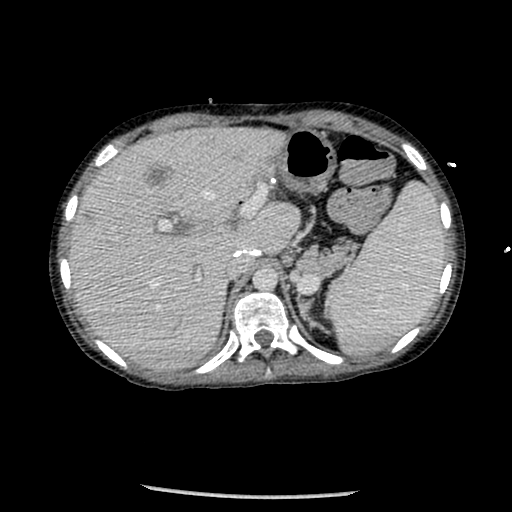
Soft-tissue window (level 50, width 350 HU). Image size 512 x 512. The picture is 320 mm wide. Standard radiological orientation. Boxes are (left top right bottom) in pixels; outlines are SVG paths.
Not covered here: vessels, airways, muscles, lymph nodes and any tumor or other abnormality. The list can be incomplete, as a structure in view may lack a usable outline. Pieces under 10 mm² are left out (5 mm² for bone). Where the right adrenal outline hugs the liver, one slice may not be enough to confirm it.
Transverse CT slice, male, 12 years old, with intravenous and oral contrast.
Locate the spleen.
Outline M410 180H417L430 190L443 227V264L435 297L423 317L387 347L366 355L346 353L340 347L330 320L328 295L356 259L366 237Z.
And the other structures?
Spinal canal: outline M261 329H268L273 332V338L271 342L265 346L259 344L254 338V334Z
Liver: outline M206 127L281 130L284 134L273 170L256 183L253 192L239 206L237 215L248 220L266 204L279 201L293 204L299 211L300 221L278 253L270 255L243 249L230 257L225 266L227 285L219 329L201 358L182 368L141 367L108 346L89 326L78 307L69 263L75 211L90 182L122 150L169 131Z
Stomach: outline M299 127H306L321 134L329 142L336 159L334 171L327 183L311 194L300 193L289 188L278 174V163L284 143L289 134Z
Pancreas: outline M340 237L354 240L359 243L357 251L349 263L326 277H323L315 272H304L297 269L296 265L298 260L313 244H319L322 249L324 247L329 248Z
Large intestine: outline M350 133L384 147L397 162L391 203L374 226L362 234L342 228L331 219L326 210L330 195L342 186L338 173L337 146Z
Left adrenal gland: outline M297 294L301 296L312 297L315 299L313 306L308 314L306 323L300 315Z
Skeleton: (60 260 70 287); (66 196 77 219); (96 145 117 165); outline M97 341H100L105 344L116 353L125 363V365L119 364L106 355L100 349Z; outline M230 332H233L237 338V346L235 350L228 358L213 369L206 372L197 371L199 368L222 350L230 338Z; outline M263 293L273 294L280 301L288 324L285 332L286 337L294 346L295 352L291 353L277 346L272 347L271 343L274 334L269 329L261 328L253 335L254 340L260 347L252 350L240 361L242 343L235 323L234 310L242 298L252 294Z; outline M293 326H295L297 332L309 345L335 356H338L341 358V361L336 364L328 363L314 355L301 344L292 340L290 337V330Z; (392 328 418 351); outline M404 145H408L419 154L425 164L424 169L419 168L408 157L403 147Z; (439 265 451 292); (440 203 450 227)
Outer skin contour: outline M314 100L358 104L386 115L412 134L444 170L463 221L465 265L457 301L437 338L420 355L403 365L326 383L169 391L137 385L90 358L76 343L60 315L50 284L48 255L52 223L60 197L94 145L124 121L159 108L206 102L275 104Z